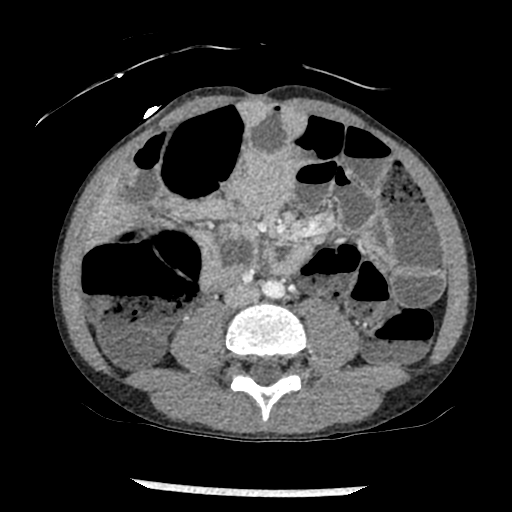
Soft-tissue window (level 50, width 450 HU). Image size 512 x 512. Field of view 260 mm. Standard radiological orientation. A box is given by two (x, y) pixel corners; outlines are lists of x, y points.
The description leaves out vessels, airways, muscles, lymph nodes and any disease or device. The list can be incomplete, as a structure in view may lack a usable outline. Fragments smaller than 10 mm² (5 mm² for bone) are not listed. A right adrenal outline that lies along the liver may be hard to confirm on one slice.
Pediatric CT, axial slice, 8-year-old boy, contrast-enhanced.
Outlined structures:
| Structure | Location |
|---|---|
| Large intestine | outline (161, 228) (181, 230) (201, 247) (201, 290) (172, 329) (159, 360) (141, 369) (122, 369) (103, 351) (94, 328) (84, 314) (79, 287) (80, 260) (87, 249) (111, 240) (125, 230); outline (229, 103) (239, 107) (245, 124) (241, 154) (231, 177) (216, 193) (200, 200) (183, 200) (171, 195) (160, 183) (158, 169) (172, 128) (185, 118); outline (348, 242) (380, 269) (393, 300) (399, 306) (422, 307) (432, 314) (435, 323) (433, 338) (421, 358) (403, 363) (365, 360) (360, 353) (358, 319) (342, 303) (309, 296) (298, 286) (298, 270) (320, 246) |
| Small intestine | outline (252, 100) (349, 122) (375, 134) (394, 150) (425, 192) (443, 236) (446, 283) (434, 302) (427, 306) (412, 306) (397, 301) (387, 273) (368, 254) (362, 239) (356, 233) (344, 233) (338, 229) (331, 198) (312, 213) (306, 213) (289, 202) (258, 219) (180, 221) (151, 211) (149, 213) (156, 223) (154, 227) (126, 227) (85, 247) (90, 223) (106, 190) (112, 183) (124, 185) (134, 179) (134, 152) (143, 141) (161, 130) (167, 129) (156, 169) (161, 189) (185, 203) (201, 202) (222, 191) (234, 176) (246, 144) (246, 119) (239, 103); outline (189, 228) (214, 233) (244, 233) (263, 241) (306, 241) (320, 234) (324, 234) (326, 238) (317, 244) (297, 270) (289, 275) (276, 275) (251, 268) (229, 287) (218, 291) (206, 291) (202, 286) (205, 251) (201, 243) (188, 231) |
| Gallbladder | (117, 163)-(135, 182) |
| Bones | outline (262, 304) (284, 308) (298, 320) (305, 336) (303, 348) (293, 354) (258, 355) (255, 353) (238, 354) (226, 346) (228, 329) (235, 317) (247, 308); outline (290, 375) (296, 375) (299, 377) (300, 388) (297, 390) (290, 390) (282, 394) (270, 408) (268, 416) (265, 420) (263, 419) (262, 409) (260, 405) (250, 394) (243, 390) (234, 391) (231, 388) (231, 383) (236, 376) (249, 377) (258, 385) (269, 387) (282, 378) |
| Skin surface | outline (288, 85) (316, 88) (355, 106) (415, 149) (439, 176) (463, 220) (473, 254) (476, 300) (469, 337) (454, 367) (427, 397) (398, 417) (367, 431) (311, 441) (238, 441) (158, 427) (128, 412) (98, 390) (76, 366) (62, 341) (52, 297) (53, 264) (62, 224) (74, 196) (92, 168) (153, 108) (199, 88) (222, 86) (261, 92) |